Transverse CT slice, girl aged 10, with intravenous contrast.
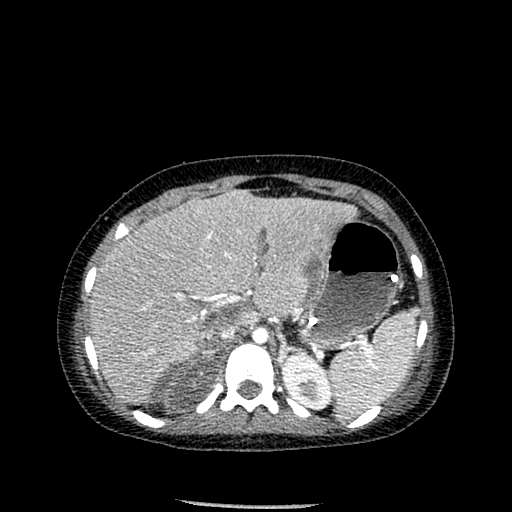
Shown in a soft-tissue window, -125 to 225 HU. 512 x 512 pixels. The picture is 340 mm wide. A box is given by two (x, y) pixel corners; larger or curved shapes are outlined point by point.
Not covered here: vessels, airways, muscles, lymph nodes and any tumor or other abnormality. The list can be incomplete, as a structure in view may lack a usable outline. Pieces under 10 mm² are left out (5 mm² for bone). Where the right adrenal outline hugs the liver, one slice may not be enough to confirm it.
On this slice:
The spinal canal is at (238, 380)-(261, 398). Liver: outline (233, 191) (246, 191) (264, 199) (303, 198) (350, 204) (357, 209) (357, 214) (338, 225) (320, 245) (307, 271) (308, 288) (298, 308) (281, 316) (265, 315) (254, 324) (246, 325) (239, 319) (246, 303) (244, 298) (216, 298) (203, 312) (211, 334) (209, 342) (168, 368) (145, 401) (123, 401) (114, 394) (106, 380) (92, 332) (92, 294) (102, 265) (127, 236) (150, 220) (191, 200). The spleen is at outline (405, 310) (410, 310) (415, 318) (413, 352) (405, 377) (379, 403) (351, 418) (337, 420) (329, 378) (332, 359) (343, 350) (367, 349) (379, 325) (388, 317). Stomach at outline (356, 220) (377, 226) (393, 241) (400, 264) (397, 292) (385, 314) (362, 334) (335, 345) (310, 345) (302, 341) (301, 332) (322, 286) (332, 240) (343, 224). Left adrenal gland at outline (279, 333) (282, 333) (284, 335) (286, 343) (289, 346) (298, 348) (301, 351) (296, 352) (290, 350) (286, 353) (284, 359) (282, 361) (279, 361) (277, 358) (280, 348) (280, 340) (277, 335). Right kidney at (164, 355)-(222, 412). The left kidney is at (282, 354)-(331, 409). Bones: (85, 268)-(96, 291); outline (88, 337) (94, 346) (97, 359) (96, 368) (94, 368) (91, 364) (86, 353) (85, 340); (116, 224)-(127, 238); outline (135, 411) (140, 411) (153, 418) (160, 420) (163, 422) (163, 424) (158, 427) (145, 425) (136, 419) (134, 416); outline (218, 384) (222, 386) (222, 390) (217, 395) (213, 403) (204, 412) (199, 413) (197, 410) (198, 405) (208, 397); (220, 344)-(277, 413); (288, 398)-(308, 417); outline (375, 406) (378, 406) (380, 409) (375, 417) (370, 421) (356, 427) (349, 426) (360, 415); (411, 255)-(422, 276); (416, 321)-(427, 346). Skin surface at outline (252, 154) (326, 156) (371, 168) (404, 195) (430, 233) (443, 261) (451, 293) (455, 332) (453, 356) (447, 379) (434, 404) (402, 431) (365, 443) (285, 451) (176, 449) (101, 426) (86, 413) (70, 389) (58, 354) (56, 315) (66, 268) (90, 226) (125, 192) (165, 168) (195, 160).